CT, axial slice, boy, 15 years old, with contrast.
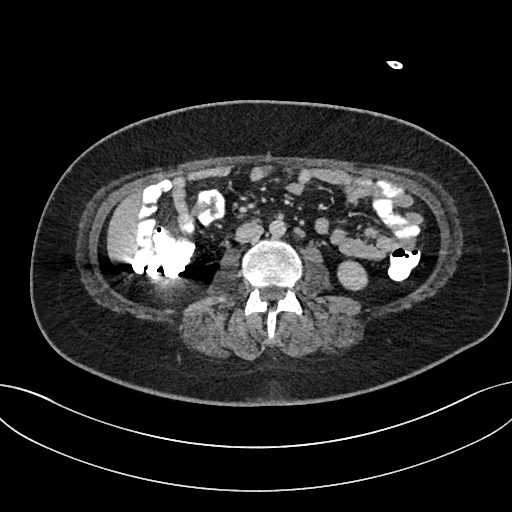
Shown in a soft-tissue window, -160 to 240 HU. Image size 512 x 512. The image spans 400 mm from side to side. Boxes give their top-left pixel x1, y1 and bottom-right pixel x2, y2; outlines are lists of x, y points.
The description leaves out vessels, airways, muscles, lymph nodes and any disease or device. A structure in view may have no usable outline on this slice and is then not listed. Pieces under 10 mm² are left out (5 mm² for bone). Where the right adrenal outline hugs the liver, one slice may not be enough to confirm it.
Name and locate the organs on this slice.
- Liver: x1=107 y1=189 x2=141 y2=265; 11.1 cm²
- Large intestine: x1=132 y1=225 x2=195 y2=276; x1=388 y1=246 x2=420 y2=280; 17.4 cm²
- Small intestine: outline [225, 165, 231, 166, 227, 175, 187, 180, 184, 185, 186, 193, 184, 200, 189, 211, 192, 210, 200, 191, 212, 189, 218, 191, 224, 199, 222, 218, 217, 218, 204, 225, 195, 217, 193, 232, 189, 235, 183, 234, 177, 222, 178, 211, 171, 193, 173, 188, 169, 188, 157, 198, 157, 208, 149, 217, 156, 221, 151, 234, 153, 247, 139, 246, 136, 248, 142, 195, 146, 187, 166, 179, 172, 180, 178, 176, 186, 176, 191, 171]; x1=250 y1=165 x2=273 y2=181; x1=281 y1=168 x2=293 y2=178; outline [304, 168, 330, 169, 366, 176, 374, 182, 388, 180, 402, 185, 413, 203, 408, 207, 395, 207, 394, 213, 404, 216, 408, 212, 415, 212, 424, 220, 418, 226, 420, 232, 414, 246, 396, 245, 380, 260, 341, 252, 336, 244, 330, 242, 330, 235, 336, 229, 373, 246, 376, 240, 363, 234, 368, 227, 387, 237, 392, 237, 394, 232, 375, 211, 370, 195, 359, 198, 357, 204, 353, 204, 347, 200, 340, 184, 313, 176, 305, 182, 300, 194, 285, 189, 288, 184, 298, 181, 298, 175]; x1=315 y1=217 x2=328 y2=234; 53.6 cm²
- Left kidney: x1=337 y1=261 x2=367 y2=291; 4.4 cm²
- Bones: x1=242 y1=241 x2=301 y2=287; x1=246 y1=289 x2=266 y2=315; outline [289, 290, 294, 294, 299, 304, 301, 312, 296, 313, 294, 311, 290, 312, 285, 310, 278, 311, 275, 314, 275, 327, 273, 331, 273, 336, 270, 337, 268, 334, 267, 325, 268, 314, 270, 312, 274, 312, 277, 309, 278, 302, 286, 296]
- Skin surface: outline [232, 100, 314, 102, 378, 112, 414, 124, 463, 153, 489, 187, 510, 244, 510, 300, 495, 328, 470, 349, 419, 375, 363, 395, 312, 405, 220, 407, 176, 401, 112, 383, 64, 359, 40, 330, 30, 297, 34, 239, 46, 203, 59, 179, 89, 147, 129, 124, 180, 108]